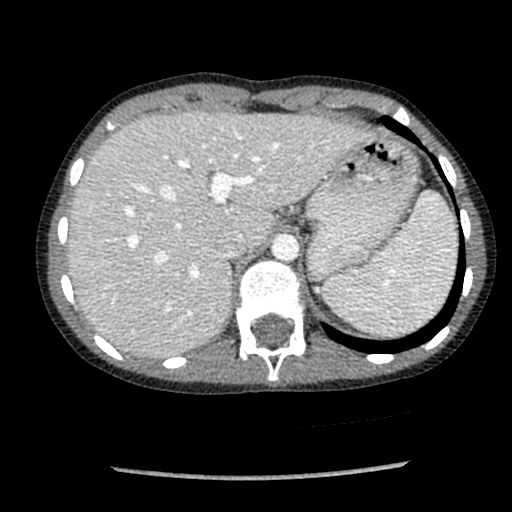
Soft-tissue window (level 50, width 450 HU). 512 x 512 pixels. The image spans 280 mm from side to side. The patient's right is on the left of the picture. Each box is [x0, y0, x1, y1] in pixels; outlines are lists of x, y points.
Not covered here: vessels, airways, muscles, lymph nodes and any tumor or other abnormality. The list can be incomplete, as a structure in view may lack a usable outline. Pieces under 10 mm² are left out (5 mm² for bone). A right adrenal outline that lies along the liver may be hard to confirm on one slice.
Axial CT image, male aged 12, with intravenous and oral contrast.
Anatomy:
- Spinal canal: outline 265,317 279,317 286,321 288,325 288,333 281,343 276,345 270,345 263,342 256,335 254,326 260,319
- Left lung: outline 461,259 463,264 463,278 455,307 447,322 425,341 399,351 370,352 345,345 327,333 325,328 328,326 346,336 375,342 391,342 415,334 434,320 446,305 456,280 458,265; [385, 118, 415, 140]
- Liver: outline 194,111 306,115 365,130 373,135 350,145 305,196 273,211 273,228 264,244 229,260 231,304 216,334 181,353 160,358 134,355 115,346 98,332 78,297 70,270 69,247 74,200 91,158 118,130 142,118
- Spleen: outline 425,189 443,197 456,228 456,263 445,299 427,322 403,335 380,336 357,329 327,304 321,287 332,275 365,264 402,228
- Stomach: outline 378,137 394,140 416,156 419,180 414,197 397,226 367,258 315,280 308,269 312,242 312,228 306,215 308,201 348,151 361,142
- Skeleton: [57, 217, 68, 243]; [61, 275, 73, 303]; [70, 158, 84, 185]; [94, 335, 122, 360]; [163, 356, 186, 368]; outline 266,261 288,267 299,283 297,302 302,307 302,332 305,344 300,355 292,353 283,358 275,380 268,379 269,368 260,355 247,353 246,359 241,357 242,340 236,313 242,302 242,277 252,266 with a hole 268,312 275,312 294,320 295,329 290,336 288,347 274,351 256,347 249,325 255,318; [367, 354, 393, 364]; [394, 108, 409, 124]; [425, 327, 449, 349]; [439, 155, 456, 185]; [460, 209, 470, 238]; [463, 268, 472, 295]
- Outer skin contour: outline 196,72 216,72 255,80 319,75 376,84 411,102 448,140 467,166 485,200 496,250 495,272 485,304 468,335 448,357 418,375 359,389 194,395 149,389 118,379 88,363 69,345 46,309 36,271 38,223 58,168 82,128 111,98 140,84